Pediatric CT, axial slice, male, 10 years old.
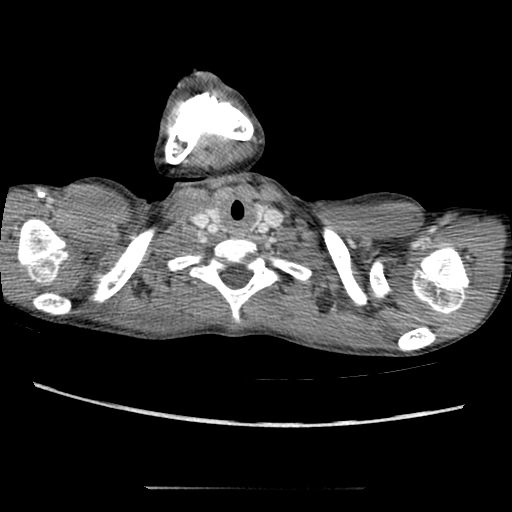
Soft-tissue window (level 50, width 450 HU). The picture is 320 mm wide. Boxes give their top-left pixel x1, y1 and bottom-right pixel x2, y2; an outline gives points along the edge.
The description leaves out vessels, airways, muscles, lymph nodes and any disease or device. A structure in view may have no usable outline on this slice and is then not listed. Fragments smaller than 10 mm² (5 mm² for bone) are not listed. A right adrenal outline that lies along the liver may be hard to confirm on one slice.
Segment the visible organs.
Spinal canal: x1=222 y1=265 x2=251 y2=289. The esophagus is at x1=229 y1=221 x2=249 y2=237. The bones are at x1=18 y1=219 x2=67 y2=281; x1=34 y1=294 x2=70 y2=313; outline [147, 231, 152, 231, 152, 235, 146, 250, 139, 264, 125, 283, 115, 293, 104, 300, 100, 301, 95, 299, 94, 296, 97, 292, 100, 278, 115, 266, 133, 239]; outline [206, 92, 211, 97, 214, 95, 219, 103, 228, 102, 239, 110, 252, 125, 251, 137, 247, 140, 238, 140, 224, 139, 215, 134, 205, 134, 199, 138, 179, 163, 168, 162, 165, 146, 169, 137, 168, 128, 175, 123, 177, 117, 175, 111, 182, 102]; x1=168 y1=255 x2=200 y2=270; outline [258, 258, 263, 260, 264, 266, 272, 271, 277, 278, 271, 284, 253, 293, 240, 305, 237, 311, 238, 320, 233, 316, 229, 302, 215, 286, 190, 274, 193, 268, 207, 266, 213, 259, 222, 264, 222, 266, 216, 270, 221, 281, 230, 289, 238, 290, 243, 288, 252, 278, 254, 271, 249, 268, 248, 265]; x1=215 y1=239 x2=255 y2=261; outline [271, 259, 279, 259, 303, 266, 307, 268, 311, 272, 311, 274, 305, 280, 298, 279, 290, 273, 276, 266]; outline [326, 229, 330, 229, 334, 232, 347, 248, 350, 258, 350, 269, 352, 271, 353, 278, 366, 297, 365, 303, 356, 303, 348, 294, 327, 248, 324, 237]; x1=370 y1=262 x2=389 y2=297; x1=398 y1=327 x2=434 y2=349; outline [447, 247, 453, 249, 459, 256, 468, 283, 463, 288, 464, 297, 459, 307, 444, 313, 434, 309, 416, 295, 413, 287, 413, 276, 417, 270, 423, 270, 421, 263, 426, 257, 437, 250]. The skin surface is at outline [194, 71, 213, 74, 245, 100, 263, 132, 264, 145, 258, 162, 260, 171, 301, 198, 332, 200, 390, 192, 406, 196, 429, 210, 484, 208, 508, 218, 510, 286, 491, 314, 468, 335, 430, 353, 414, 357, 379, 357, 324, 351, 268, 335, 135, 338, 43, 321, 7, 302, 1, 295, 0, 229, 1, 213, 10, 192, 23, 184, 57, 186, 82, 178, 99, 177, 113, 180, 142, 198, 160, 198, 170, 185, 154, 159, 160, 119, 174, 88].